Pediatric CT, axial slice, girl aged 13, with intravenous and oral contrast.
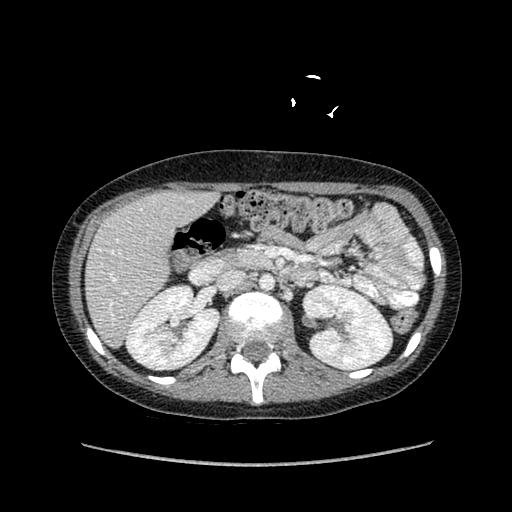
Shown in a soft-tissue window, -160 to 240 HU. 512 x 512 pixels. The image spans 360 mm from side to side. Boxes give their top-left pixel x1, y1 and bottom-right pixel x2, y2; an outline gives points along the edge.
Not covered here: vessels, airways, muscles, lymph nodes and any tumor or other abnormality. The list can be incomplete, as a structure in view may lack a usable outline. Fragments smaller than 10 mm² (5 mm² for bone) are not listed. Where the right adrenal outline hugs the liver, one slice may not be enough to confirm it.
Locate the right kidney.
Outline [179, 285, 189, 287, 193, 296, 187, 308, 171, 319, 170, 325, 175, 329, 181, 328, 202, 310, 213, 308, 219, 314, 215, 329, 201, 352, 185, 365, 176, 369, 146, 367, 127, 350, 128, 329, 152, 298].
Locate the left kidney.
Outline [321, 285, 351, 290, 378, 310, 392, 333, 391, 347, 383, 357, 368, 366, 345, 370, 328, 365, 312, 353, 310, 338, 317, 332, 335, 326, 325, 319, 311, 319, 304, 312, 305, 294].
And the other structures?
- Spinal canal: x1=243 y1=340 x2=267 y2=361
- Liver: outline [188, 190, 214, 191, 220, 195, 202, 214, 174, 229, 168, 245, 169, 272, 165, 281, 134, 313, 121, 343, 112, 348, 96, 330, 85, 296, 85, 268, 92, 240, 104, 220, 127, 204, 150, 194]
- Pancreas: x1=237 y1=248 x2=271 y2=269
- Duodenum: x1=188 y1=251 x2=234 y2=285; x1=295 y1=270 x2=315 y2=280
- Small intestine: outline [376, 203, 393, 207, 421, 248, 426, 279, 418, 291, 417, 303, 411, 307, 396, 309, 378, 303, 354, 287, 326, 283, 318, 278, 316, 272, 321, 268, 332, 275, 345, 277, 366, 265, 371, 249, 356, 235, 331, 256, 295, 250, 260, 237, 264, 229, 273, 226, 305, 241]
- Large intestine: x1=170 y1=217 x2=226 y2=274; outline [247, 189, 311, 198, 325, 197, 332, 200, 346, 198, 353, 204, 353, 213, 317, 232, 309, 225, 303, 231, 296, 232, 289, 225, 281, 227, 274, 223, 254, 231, 248, 221, 240, 217, 224, 217, 219, 208, 223, 196]; x1=389 y1=309 x2=418 y2=334
- Skeleton: outline [89, 329, 95, 334, 100, 341, 104, 352, 103, 353, 100, 353, 91, 344, 87, 335, 87, 331]; x1=149 y1=376 x2=174 y2=384; x1=229 y1=292 x2=282 y2=328; outline [237, 353, 256, 369, 272, 353, 274, 353, 279, 359, 279, 368, 275, 371, 271, 371, 264, 378, 262, 384, 262, 401, 258, 403, 255, 402, 252, 398, 251, 384, 247, 375, 242, 371, 232, 371, 231, 361]; x1=350 y1=369 x2=371 y2=378; x1=404 y1=333 x2=420 y2=356; x1=430 y1=248 x2=441 y2=274
- Outer skin contour: outline [207, 150, 277, 150, 359, 158, 408, 175, 432, 196, 457, 242, 461, 261, 461, 295, 447, 341, 413, 382, 388, 398, 324, 417, 222, 421, 145, 409, 105, 387, 82, 364, 60, 329, 52, 299, 54, 254, 66, 223, 85, 199, 115, 178, 158, 160]